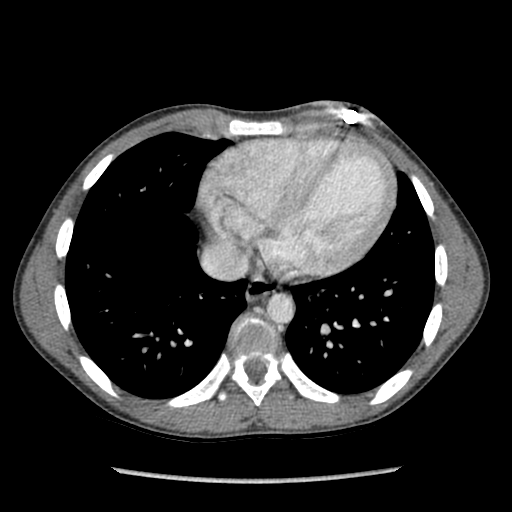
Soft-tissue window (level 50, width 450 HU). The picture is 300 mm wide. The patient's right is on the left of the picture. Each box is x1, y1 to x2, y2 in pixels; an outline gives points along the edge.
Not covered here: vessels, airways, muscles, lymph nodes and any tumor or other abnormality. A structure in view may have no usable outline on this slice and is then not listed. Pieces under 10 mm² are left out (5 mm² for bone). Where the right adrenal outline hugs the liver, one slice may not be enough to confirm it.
Transverse CT slice, 12-year-old boy, IV and oral contrast given.
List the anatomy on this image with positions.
Right lung: outline [170, 132, 226, 142, 204, 165, 193, 204, 186, 210, 176, 211, 170, 225, 180, 241, 192, 227, 196, 236, 195, 257, 205, 275, 218, 282, 246, 282, 243, 291, 245, 306, 229, 324, 215, 362, 201, 379, 175, 395, 144, 397, 114, 381, 80, 340, 66, 291, 66, 260, 84, 202, 108, 167, 145, 140] with a hole [150, 329, 161, 336, 158, 342, 152, 338, 133, 340, 129, 337, 134, 331] with a hole [186, 337, 194, 341, 189, 348, 182, 343] with a hole [170, 339, 179, 343, 175, 349, 169, 346] with a hole [142, 345, 150, 347, 145, 354, 139, 350]. Heart at outline [265, 137, 360, 142, 378, 148, 388, 159, 395, 176, 393, 208, 374, 242, 356, 262, 324, 277, 298, 282, 280, 281, 254, 248, 223, 230, 201, 209, 197, 192, 208, 166, 226, 150]. Spinal canal: x1=244 y1=359 x2=266 y2=378. Esophagus: x1=246 y1=279 x2=272 y2=303. The left lung is at outline [401, 173, 417, 195, 433, 242, 431, 307, 419, 341, 390, 376, 362, 391, 334, 391, 309, 377, 288, 348, 286, 332, 298, 308, 293, 289, 340, 274, 366, 256, 396, 209, 398, 176] with a hole [394, 279, 398, 281, 394, 285, 394, 293, 385, 298, 382, 293] with a hole [320, 287, 326, 290, 319, 298, 313, 296, 309, 302, 306, 295] with a hole [354, 317, 362, 324, 357, 330, 350, 326] with a hole [335, 319, 344, 325, 344, 329, 333, 330, 329, 337, 344, 347, 340, 349, 335, 345, 328, 350, 319, 337, 319, 325]. Skeleton at x1=54 y1=286 x2=69 y2=326; x1=56 y1=220 x2=72 y2=255; outline [82, 358, 87, 358, 90, 360, 104, 373, 113, 391, 112, 394, 100, 387, 87, 374, 81, 363]; outline [107, 156, 111, 157, 107, 166, 90, 186, 85, 187, 84, 181, 87, 175, 101, 160]; outline [222, 356, 226, 357, 229, 363, 229, 369, 209, 398, 197, 403, 180, 407, 175, 406, 171, 403, 175, 398, 191, 390, 199, 384, 212, 371]; x1=230 y1=120 x2=281 y2=133; outline [268, 355, 277, 362, 279, 377, 269, 387, 261, 401, 258, 404, 256, 404, 234, 379, 233, 374, 235, 369, 235, 363, 242, 357, 244, 359, 243, 369, 247, 376, 248, 383, 252, 386, 259, 386, 264, 382, 265, 376, 268, 371, 269, 361, 266, 357]; outline [286, 355, 290, 356, 295, 365, 309, 380, 321, 388, 334, 394, 337, 397, 337, 399, 334, 402, 317, 401, 303, 395, 297, 389, 281, 367, 281, 361]; outline [403, 371, 408, 371, 410, 373, 407, 381, 394, 394, 384, 401, 380, 403, 374, 403, 373, 400, 380, 388, 393, 376]; outline [413, 178, 416, 178, 421, 183, 429, 195, 433, 205, 433, 210, 431, 213, 428, 213, 424, 208, 415, 188]; x1=424 y1=306 x2=441 y2=344; x1=436 y1=246 x2=447 y2=283. Outer skin contour: outline [318, 100, 347, 102, 377, 116, 431, 170, 472, 226, 487, 258, 489, 293, 471, 333, 438, 372, 401, 407, 377, 421, 348, 429, 301, 435, 195, 439, 148, 431, 105, 412, 35, 350, 22, 332, 14, 312, 13, 287, 18, 266, 40, 220, 62, 185, 86, 156, 110, 135, 131, 121, 161, 108, 211, 104, 238, 110, 273, 110].